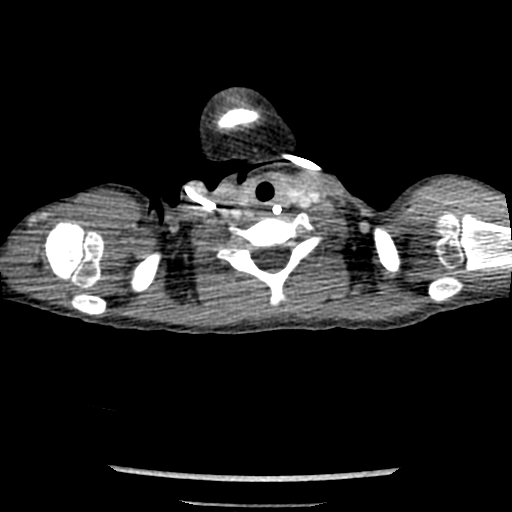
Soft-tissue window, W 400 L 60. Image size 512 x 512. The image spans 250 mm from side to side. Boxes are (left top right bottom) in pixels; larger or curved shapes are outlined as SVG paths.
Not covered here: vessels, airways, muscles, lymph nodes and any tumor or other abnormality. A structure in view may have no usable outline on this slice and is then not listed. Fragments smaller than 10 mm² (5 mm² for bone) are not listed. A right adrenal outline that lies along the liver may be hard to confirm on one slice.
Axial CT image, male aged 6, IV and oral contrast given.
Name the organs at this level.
Spinal canal and esophagus.
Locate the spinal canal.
At (251 244 291 273).
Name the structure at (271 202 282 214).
Esophagus.
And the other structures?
Bones: outline M60 222L75 223L85 234L94 232L103 242V249L99 259L100 278L87 287L76 288L70 276L67 278L60 277L54 272L48 260L45 244L50 232Z; (72 295 105 313); (132 254 158 291); outline M312 237L319 239L317 244L311 250L298 258L281 286L280 293L283 297L274 304L270 300L272 295L271 288L264 281L252 273L237 269L226 259L218 256L221 250H247L250 258L258 269L274 274L282 270L290 260L292 251L296 246L294 244L289 245L288 243H294L297 245Z; (220 109 255 127); outline M302 213L307 216L308 222L312 228L308 229L304 226H300V223L297 225L295 233L282 243L255 246L248 239L234 233L230 229L232 226L241 230H247L263 218H280L288 220V222L291 223L299 214Z; (375 229 398 271); (429 278 461 300); outline M449 213L458 220L459 238L462 237V219L467 214L481 222L508 227L510 247L504 251L510 253V265L508 267L496 266L469 270L466 267L467 259L459 260L453 264L442 263L431 243L443 237L438 231V221Z
Skin surface: outline M229 88H247L268 100L291 129L299 151L322 172L333 175L356 196L371 204H386L419 180L437 174H460L494 188L510 207V292L396 329H279L233 335L108 327L43 311L1 294V239L25 216L45 204L100 184H121L135 189L155 204L174 206L178 203V195L189 184L214 182L227 171L236 170L244 174L255 168L258 164L254 159H238L221 165L209 159L200 145V119L206 105L219 92Z